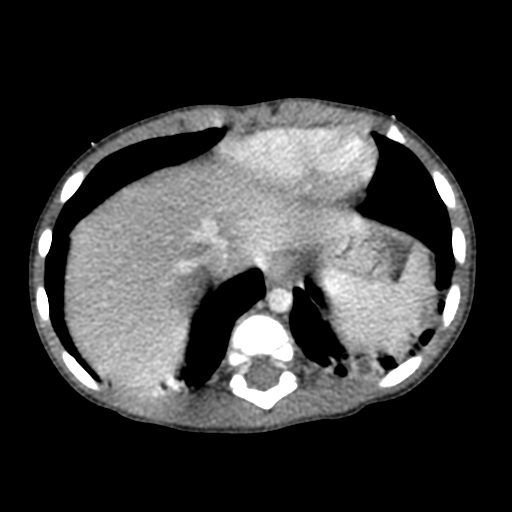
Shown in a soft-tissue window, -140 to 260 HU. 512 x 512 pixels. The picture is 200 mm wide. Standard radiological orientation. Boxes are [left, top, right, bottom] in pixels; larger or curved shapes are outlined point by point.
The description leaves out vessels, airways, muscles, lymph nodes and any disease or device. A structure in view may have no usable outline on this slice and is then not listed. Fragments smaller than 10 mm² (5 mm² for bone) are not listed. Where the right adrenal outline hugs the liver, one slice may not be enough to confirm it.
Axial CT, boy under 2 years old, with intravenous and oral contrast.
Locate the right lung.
Outline 211,128 222,132 211,146 178,163 163,165 128,181 90,209 69,230 61,280 61,316 76,352 72,353 54,327 46,292 46,257 64,205 108,156 146,140 194,134; outline 251,270 260,272 265,289 263,294 235,318 223,356 210,375 199,384 189,383 184,375 188,369 188,357 197,315 223,284.
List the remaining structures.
Liver: outline 207,157 224,160 288,196 340,215 346,221 347,229 328,240 263,253 229,273 206,274 191,297 181,353 173,372 149,384 111,383 91,366 69,328 67,281 71,236 85,219 130,186
Heart: outline 344,124 356,126 368,134 377,150 377,160 366,186 360,192 336,201 319,202 283,191 225,159 215,150 228,132 257,133 280,127 313,130 337,128
Spinal canal: [246, 356, 279, 388]
Esophagus: [267, 253, 296, 281]
Left lung: outline 307,282 313,284 319,290 322,297 321,302 313,300 312,303 318,316 329,328 340,346 339,354 336,357 330,356 325,364 315,361 304,352 297,343 290,327 294,292 296,289 304,290; outline 375,132 401,144 420,161 445,206 451,230 453,268 443,286 437,284 436,255 431,249 414,235 367,216 360,210 379,161 373,136; [360, 282, 369, 291]
Stomach: outline 355,229 375,234 385,242 393,262 393,274 389,279 374,277 316,261 320,250 326,243 338,240 349,231
Spleen: outline 416,251 427,254 437,292 433,313 423,330 409,345 396,351 373,349 350,340 336,322 320,269 328,266 394,284 408,257
Bones: [36, 287, 48, 320]; [38, 229, 51, 256]; [60, 172, 83, 201]; outline 64,352 71,356 90,376 97,386 96,389 88,387 73,374 63,360 62,354; [229, 315, 292, 365]; outline 285,371 290,372 295,377 294,381 296,387 280,398 271,407 266,409 236,395 230,385 232,378 236,374 239,374 245,381 246,386 248,388 266,391 279,383 280,376; [380, 356, 421, 386]; [387, 126, 404, 142]; [433, 171, 455, 207]; [443, 285, 459, 325]; [453, 227, 465, 262]
Skin surface: outline 289,97 343,102 385,114 408,129 452,176 469,213 475,246 473,296 455,342 421,382 397,397 343,417 264,432 183,431 130,419 91,401 75,389 57,367 43,340 33,305 34,238 59,183 82,157 104,140 153,116 195,105 244,104